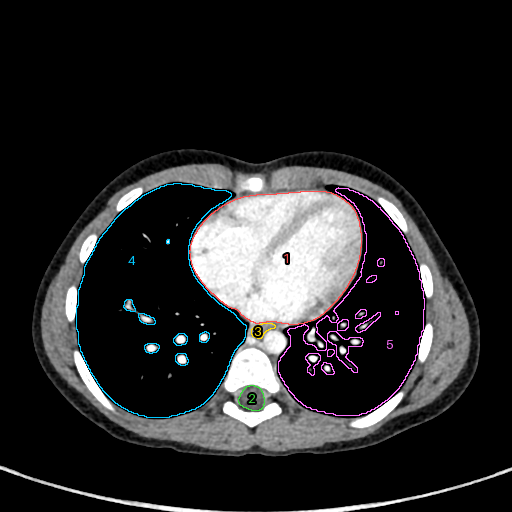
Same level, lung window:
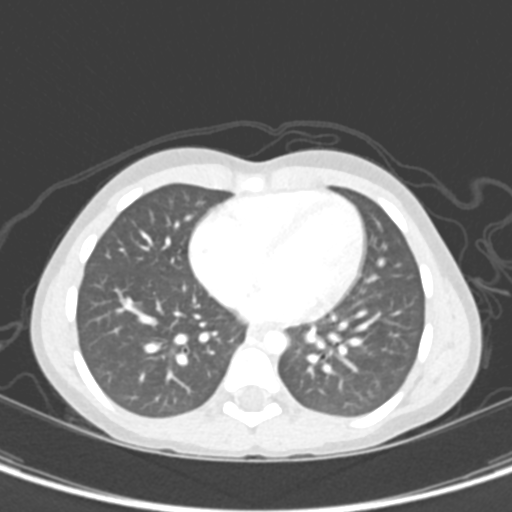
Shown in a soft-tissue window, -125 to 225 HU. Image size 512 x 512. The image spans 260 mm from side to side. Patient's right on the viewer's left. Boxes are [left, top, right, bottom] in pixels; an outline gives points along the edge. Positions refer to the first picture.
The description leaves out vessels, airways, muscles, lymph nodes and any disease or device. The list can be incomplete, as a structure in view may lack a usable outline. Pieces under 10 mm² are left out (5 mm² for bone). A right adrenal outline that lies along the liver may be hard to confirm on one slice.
Axial CT, 6-year-old female, contrast given.
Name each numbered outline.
1: heart
2: spinal canal
3: esophagus
4: right lung
5: left lung
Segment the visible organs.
Right lung: outline 173,183 231,193 196,225 189,240 188,258 197,280 212,297 233,312 246,329 245,337 234,351 219,385 203,404 169,417 146,417 115,403 90,372 78,344 78,289 87,260 114,219 142,195 with a hole 139,313 152,317 155,322 142,322 with a hole 179,333 183,333 187,340 177,345 173,339 with a hole 148,343 159,347 155,352 147,352 144,346 with a hole 178,353 186,355 186,364 181,365 175,360; 68.6 cm²
Heart: outline 300,191 331,192 352,206 361,232 357,267 342,294 319,317 298,324 255,323 220,301 201,282 190,260 192,238 211,213 234,199; 47.1 cm²
Spinal canal: [238, 385, 264, 410]
Esophagus: [251, 323, 275, 338]
Left lung: outline 338,187 348,188 372,200 399,229 415,259 424,298 423,330 415,360 405,379 387,400 359,415 335,415 306,407 288,390 278,372 278,361 290,345 289,328 307,325 303,335 305,342 318,350 326,348 326,342 316,332 316,323 326,315 332,322 336,321 334,308 361,275 366,251 364,225 354,204 335,191 with a hole 378,312 380,315 364,330 358,332 355,329 with a hole 343,319 348,321 348,326 338,330 337,324 with a hole 330,331 344,339 362,339 360,346 349,346 345,356 357,368 356,372 336,355 336,345 327,339 with a hole 309,353 320,356 313,366 312,375 307,371 310,364 305,358 with a hole 324,362 331,365 332,374 321,368; 42.2 cm²
Bones: [65, 287, 76, 320]; outline 75,352 77,352 80,355 94,382 111,406 111,409 105,406 90,391 82,379 74,359; [79, 235, 95, 261]; [117, 188, 141, 210]; outline 227,402 231,402 239,410 244,412 260,412 271,403 275,403 280,408 281,411 270,418 262,420 253,426 250,426 229,415 223,410 224,405; [225, 348, 279, 392]; [244, 178, 262, 191]; outline 399,393 402,394 400,400 380,420 365,427 356,427 352,425 353,422 372,413; [379, 198, 407, 231]; [419, 324, 432, 361]; [421, 265, 432, 296]
Skin surface: outline 178,149 209,150 248,161 265,161 308,151 338,152 376,166 401,184 434,227 475,306 480,334 479,357 473,377 462,394 435,417 375,445 331,455 288,457 203,457 137,448 113,437 75,409 46,375 34,348 32,316 40,282 75,221 109,182 145,158